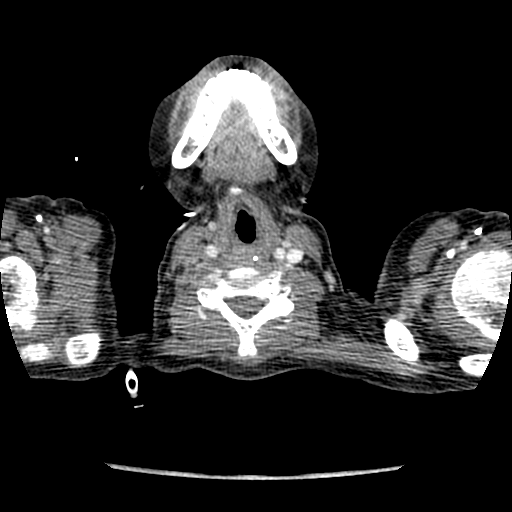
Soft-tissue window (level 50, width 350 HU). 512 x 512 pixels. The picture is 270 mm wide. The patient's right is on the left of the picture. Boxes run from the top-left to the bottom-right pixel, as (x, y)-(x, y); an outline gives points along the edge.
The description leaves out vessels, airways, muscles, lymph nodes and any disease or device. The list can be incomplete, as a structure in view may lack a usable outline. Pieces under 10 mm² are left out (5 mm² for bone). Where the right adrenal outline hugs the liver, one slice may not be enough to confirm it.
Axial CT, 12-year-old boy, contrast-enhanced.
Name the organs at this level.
Spinal canal and esophagus.
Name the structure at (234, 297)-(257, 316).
Spinal canal.
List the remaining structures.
- Esophagus: (243, 249)-(262, 265)
- Skeleton: (1, 256)-(37, 329); (22, 344)-(47, 359); (66, 334)-(99, 363); outline (229, 69) (247, 70) (272, 87) (270, 91) (279, 123) (285, 128) (296, 149) (293, 163) (284, 164) (274, 156) (257, 128) (250, 127) (252, 120) (245, 106) (239, 100) (233, 100) (222, 112) (210, 140) (197, 157) (186, 167) (173, 165) (172, 153) (192, 115) (200, 90) (211, 77); outline (277, 272) (281, 273) (278, 281) (279, 286) (281, 288) (289, 287) (286, 297) (293, 304) (293, 308) (286, 315) (269, 319) (263, 323) (253, 335) (255, 353) (253, 355) (241, 355) (238, 351) (240, 339) (237, 331) (217, 308) (202, 305) (197, 292) (201, 288) (215, 289) (218, 286) (217, 282) (221, 279) (229, 282) (228, 285) (233, 288) (247, 289) (264, 279) (271, 279) (271, 274) with a hole (237, 294) (255, 295) (260, 298) (267, 297) (269, 302) (253, 317) (245, 320) (237, 316) (222, 300) (224, 296) (230, 297); (229, 268)-(257, 279); (384, 319)-(418, 361); outline (490, 251) (504, 251) (510, 259) (509, 290) (505, 312) (495, 339) (483, 334) (477, 326) (467, 321) (464, 315) (458, 313) (451, 289) (457, 271) (468, 258) (479, 252) (487, 254); (460, 354)-(490, 374)
- Outer skin contour: outline (231, 55) (250, 56) (270, 65) (288, 82) (311, 113) (318, 140) (318, 163) (308, 205) (327, 235) (340, 274) (353, 290) (366, 293) (374, 286) (388, 248) (397, 234) (424, 214) (477, 209) (498, 212) (510, 218) (510, 302) (489, 360) (470, 388) (449, 394) (414, 394) (315, 370) (296, 370) (260, 379) (235, 379) (203, 370) (164, 372) (145, 369) (66, 381) (44, 379) (27, 368) (1, 302) (1, 211) (15, 198) (42, 195) (76, 200) (101, 212) (111, 223) (115, 235) (113, 286) (119, 320) (127, 328) (142, 328) (151, 314) (164, 249) (180, 219) (177, 204) (150, 163) (148, 136) (152, 118) (169, 93) (209, 62)